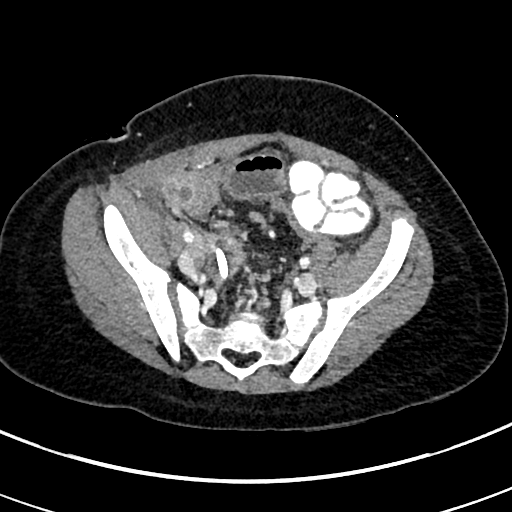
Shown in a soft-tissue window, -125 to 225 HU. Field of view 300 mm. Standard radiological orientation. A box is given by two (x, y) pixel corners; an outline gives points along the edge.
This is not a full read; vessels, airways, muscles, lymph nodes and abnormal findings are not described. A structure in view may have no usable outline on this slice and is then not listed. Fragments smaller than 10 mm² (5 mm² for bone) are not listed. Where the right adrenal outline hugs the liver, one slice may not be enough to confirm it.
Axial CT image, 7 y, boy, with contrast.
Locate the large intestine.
Outline (276, 197) (282, 197) (287, 201) (293, 217) (302, 228) (309, 232) (333, 236) (337, 239) (338, 244) (333, 245) (330, 243) (323, 242) (307, 242) (299, 238) (288, 223) (286, 217) (283, 214) (274, 211) (270, 207) (270, 202).
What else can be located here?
- Small intestine: outline (267, 149) (281, 150) (295, 158) (358, 178) (371, 198) (373, 220) (357, 234) (332, 235) (302, 226) (284, 196) (276, 195) (255, 204) (221, 199) (209, 210) (210, 217) (243, 226) (248, 232) (248, 243) (243, 265) (228, 286) (218, 293) (202, 262) (205, 240) (201, 231) (189, 220) (152, 203) (150, 196) (158, 186) (179, 174)
- Bones: outline (109, 205) (118, 210) (142, 253) (168, 275) (166, 292) (176, 321) (179, 347) (177, 360) (172, 357) (159, 336) (137, 284) (109, 246) (104, 229) (104, 212); outline (178, 284) (197, 298) (197, 318) (209, 328) (226, 328) (242, 320) (257, 324) (265, 336) (279, 340) (288, 332) (284, 317) (288, 310) (310, 303) (315, 298) (321, 314) (306, 341) (300, 346) (291, 344) (297, 349) (291, 359) (283, 363) (260, 365) (240, 379) (214, 359) (199, 359) (185, 341) (186, 326) (178, 300) with a hole (223, 347) (246, 352) (256, 350) (262, 356) (247, 368) (237, 368) (220, 354); (243, 313)-(256, 319); outline (400, 218) (413, 228) (413, 232) (397, 273) (381, 291) (349, 319) (318, 369) (306, 381) (295, 382) (290, 376) (312, 340) (324, 328) (328, 300) (352, 294) (367, 281) (388, 247) (392, 222)
- Skin surface: outline (238, 74) (314, 78) (339, 84) (363, 95) (386, 111) (413, 137) (451, 184) (491, 250) (510, 294) (510, 327) (501, 348) (489, 367) (467, 387) (426, 405) (333, 429) (297, 433) (217, 431) (169, 425) (132, 411) (71, 401) (31, 385) (1, 366) (0, 229) (1, 221) (20, 195) (59, 159) (91, 140) (117, 133) (136, 114) (151, 105) (196, 84)